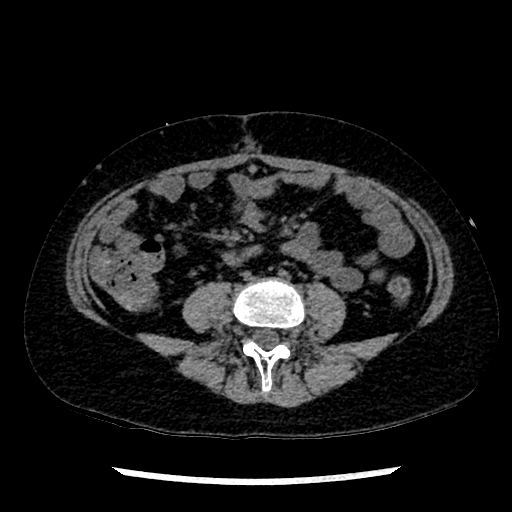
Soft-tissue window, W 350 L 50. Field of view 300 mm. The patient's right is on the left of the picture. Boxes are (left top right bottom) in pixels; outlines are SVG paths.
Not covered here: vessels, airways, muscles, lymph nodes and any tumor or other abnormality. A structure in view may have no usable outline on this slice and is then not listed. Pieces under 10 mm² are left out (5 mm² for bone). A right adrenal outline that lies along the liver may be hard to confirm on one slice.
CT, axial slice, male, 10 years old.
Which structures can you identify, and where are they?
[{"structure": "small intestine", "location": ["outline M129 198L133 199L136 202V208L121 222V229L111 243L101 241L99 238V233L105 220L118 205Z", "outline M170 175H178L183 177L185 180L183 191L172 202L168 201L161 194H153L146 187L147 183L152 180Z", "(172 243 186 257)", "outline M198 172H213L215 174V177L210 183L203 187H192L188 183V177L190 174Z", "outline M252 244H260L263 247V250L240 265L234 267L228 265L223 261L215 251L217 248L233 249L241 248Z", "outline M316 171L327 172L330 176L319 186L281 181L276 185L271 195L254 202L259 209L275 216L273 224L265 231H256L231 217L230 205L234 192L226 178L228 174L237 172L249 179H256L278 172Z", "outline M337 175L355 178L377 190L397 209L415 238L413 247L407 253L399 257H380L378 265L387 270L383 282H373L366 275L363 284L354 291L337 289L326 277L278 249L281 244L289 242L308 220L319 228V245L327 251L341 252L345 266L353 267L357 256L376 246L380 231L363 223V212L342 193L333 190Z"]},
{"structure": "large intestine", "location": ["outline M127 231L155 239L163 247V267L153 275L160 291V304L155 310L133 312L126 309L90 277L88 257L92 248L97 245L113 249L116 247L117 238Z", "outline M396 272L405 275L413 285V291L409 301L403 307H396L393 304L387 291L388 280Z"]},
{"structure": "urinary bladder", "location": ["(248 164 257 172)"]},
{"structure": "bones", "location": ["outline M269 281L281 282L291 287L299 296L303 307V317L296 325L288 327L249 325L236 316L234 307L239 295L250 286Z", "outline M250 342H253L265 352H269L278 345H284L289 350V355L286 358L280 357L273 363L270 370L271 385L269 389L266 391L262 388V374L256 361L252 356L246 355L243 351L244 345Z"]},
{"structure": "skin surface", "location": ["outline M275 110L337 118L379 134L417 161L464 217L491 279L499 317L495 343L472 390L458 404L414 421L366 433L314 439L168 435L98 415L59 399L42 382L30 362L24 341L23 319L26 293L36 259L50 227L73 191L106 156L149 130L197 116Z"]}]